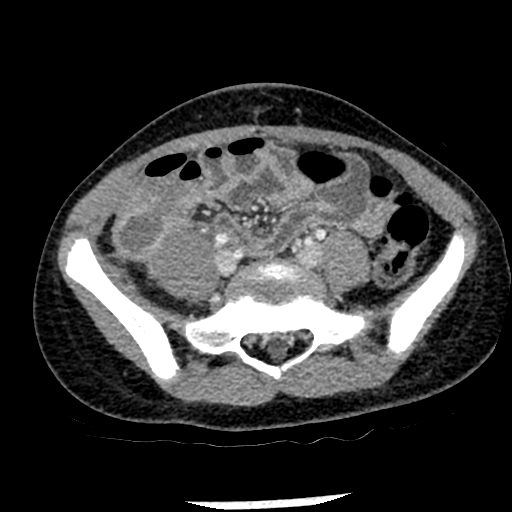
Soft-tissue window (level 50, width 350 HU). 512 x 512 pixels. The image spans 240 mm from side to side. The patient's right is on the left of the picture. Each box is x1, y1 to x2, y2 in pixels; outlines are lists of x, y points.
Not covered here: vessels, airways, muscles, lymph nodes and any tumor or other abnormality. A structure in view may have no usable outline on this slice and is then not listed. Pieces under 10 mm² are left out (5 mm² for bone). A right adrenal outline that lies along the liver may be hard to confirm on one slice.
Transverse CT slice, 7 y, girl, IV contrast given.
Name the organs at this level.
Large intestine and small intestine.
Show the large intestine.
Outline [178, 151, 190, 154, 200, 163, 203, 177, 174, 198, 167, 227, 152, 254, 140, 263, 127, 263, 116, 255, 111, 245, 111, 232, 120, 197, 147, 162, 160, 154]; x1=295 y1=148 x2=347 y2=183; outline [373, 174, 389, 177, 399, 190, 408, 190, 414, 196, 415, 202, 426, 208, 431, 219, 427, 241, 417, 255, 411, 278, 398, 289, 387, 292, 378, 289, 372, 279, 371, 246, 386, 226, 392, 212, 399, 206, 389, 197, 379, 197, 370, 191, 368, 181].
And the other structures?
Small intestine: outline [254, 134, 269, 136, 279, 145, 295, 150, 298, 153, 293, 161, 294, 167, 317, 185, 329, 183, 348, 170, 339, 152, 358, 153, 371, 169, 366, 182, 369, 193, 376, 198, 385, 197, 397, 207, 374, 237, 366, 237, 338, 225, 315, 224, 303, 230, 281, 252, 262, 257, 250, 257, 224, 232, 214, 227, 213, 218, 219, 212, 229, 214, 251, 235, 262, 236, 278, 218, 277, 209, 264, 197, 256, 196, 240, 211, 215, 198, 186, 212, 171, 210, 182, 192, 205, 177, 197, 157, 203, 148]
Bones: outline [79, 239, 87, 240, 101, 270, 112, 284, 158, 322, 177, 366, 171, 377, 166, 379, 159, 377, 152, 370, 138, 343, 125, 326, 92, 292, 68, 275, 66, 272, 68, 253]; outline [245, 296, 271, 306, 280, 306, 307, 296, 339, 314, 360, 316, 364, 324, 359, 331, 339, 343, 319, 344, 302, 360, 284, 370, 281, 368, 276, 378, 246, 363, 235, 351, 202, 351, 186, 335, 187, 324, 208, 318, 229, 302, 235, 303] with a hole [300, 328, 308, 328, 313, 333, 312, 346, 280, 369, 249, 357, 239, 346, 240, 338, 249, 332]; outline [455, 236, 460, 237, 464, 243, 463, 261, 455, 281, 426, 317, 409, 345, 402, 351, 396, 352, 388, 345, 394, 313, 436, 270]
Skin surface: outline [254, 82, 305, 86, 357, 106, 443, 163, 480, 196, 497, 220, 510, 250, 510, 302, 494, 345, 476, 370, 438, 394, 414, 403, 336, 421, 276, 430, 221, 432, 180, 425, 139, 424, 99, 413, 63, 387, 49, 368, 38, 344, 33, 321, 33, 293, 50, 227, 78, 184, 146, 124, 206, 92]